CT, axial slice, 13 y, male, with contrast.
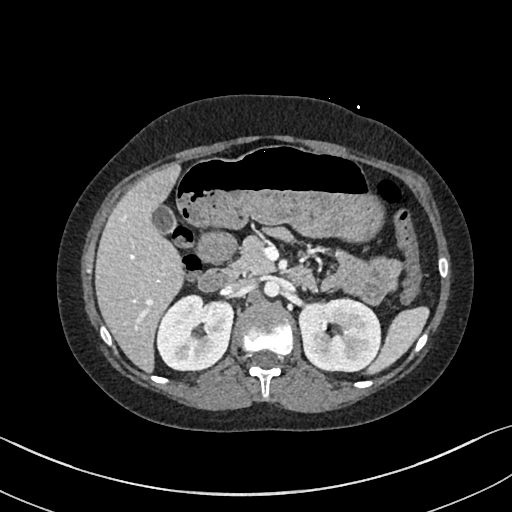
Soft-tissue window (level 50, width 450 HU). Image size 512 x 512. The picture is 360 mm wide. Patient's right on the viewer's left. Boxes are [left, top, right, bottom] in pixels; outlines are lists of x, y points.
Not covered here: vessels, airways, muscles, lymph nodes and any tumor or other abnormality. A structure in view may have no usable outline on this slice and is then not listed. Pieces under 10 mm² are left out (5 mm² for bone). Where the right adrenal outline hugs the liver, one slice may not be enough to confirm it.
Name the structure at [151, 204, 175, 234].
Gallbladder.
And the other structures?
Spinal canal: [255, 350, 277, 368]
Liver: outline 176,164 180,168 179,173 166,197 150,210 149,222 152,229 176,250 183,279 156,325 153,369 144,371 121,348 102,315 96,294 97,253 108,219 121,198 149,175
Spleen: outline 421,306 425,306 429,311 423,327 416,339 390,365 374,373 367,373 366,370 382,350 390,327 396,316 402,311 412,310
Stomach: outline 267,145 291,145 355,161 383,206 385,217 381,231 368,241 352,242 334,237 308,237 290,224 263,224 252,217 241,229 195,226 184,220 176,205 175,194 180,177 190,166 205,159 237,159 250,150
Pancreas: outline 250,234 256,235 264,243 263,256 274,264 275,270 273,272 259,275 250,271 232,267 232,264 242,253 241,245 243,239
Duodenum: [197, 231, 236, 262]; [198, 267, 235, 292]
Small intestine: [262, 226, 293, 241]; outline 337,248 368,262 381,255 401,261 404,266 399,274 396,290 387,292 378,305 371,305 343,292 340,287 311,292 304,285 292,283 285,277 283,273 285,270 303,264 312,270 319,285 338,269 339,262 335,254
Large intestine: [170, 224, 195, 248]; [182, 252, 202, 281]; outline 383,177 392,179 402,188 405,205 409,212 417,241 422,274 421,289 418,296 408,305 402,304 399,299 403,290 400,283 407,273 407,267 398,247 393,222 396,207 385,203 376,191 376,185
Right kidney: outline 192,295 198,296 204,305 211,301 223,301 232,308 233,318 227,347 215,362 204,369 175,369 160,355 157,347 158,330 166,312 181,299
Left kidney: outline 335,299 351,299 364,304 372,310 379,322 378,350 362,369 325,370 314,365 304,353 299,314 309,304 327,303
Skeleton: [100, 327, 111, 343]; [152, 376, 166, 383]; [244, 324, 292, 354]; outline 253,366 259,367 263,370 269,370 272,368 279,368 280,370 278,375 273,375 270,378 269,391 266,396 264,396 262,392 262,384 260,378 256,375 250,374 250,368; [355, 381, 371, 387]; [416, 335, 426, 350]; [440, 258, 447, 276]
Outer skin contour: outline 234,94 315,98 384,124 425,158 455,198 467,226 473,256 473,291 467,322 445,369 427,389 400,409 359,425 315,431 182,429 156,423 119,404 96,384 73,354 58,308 56,266 62,235 76,202 105,164 152,121 197,100